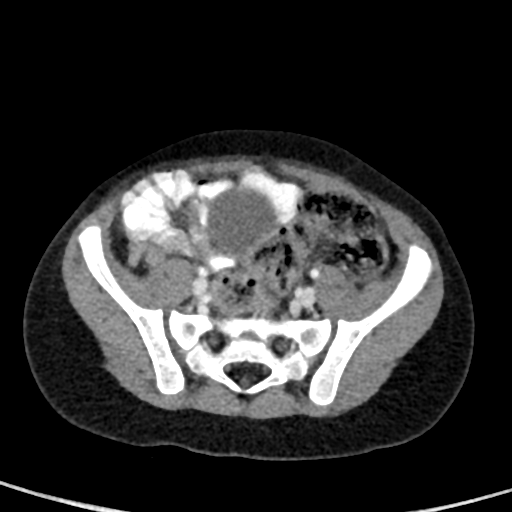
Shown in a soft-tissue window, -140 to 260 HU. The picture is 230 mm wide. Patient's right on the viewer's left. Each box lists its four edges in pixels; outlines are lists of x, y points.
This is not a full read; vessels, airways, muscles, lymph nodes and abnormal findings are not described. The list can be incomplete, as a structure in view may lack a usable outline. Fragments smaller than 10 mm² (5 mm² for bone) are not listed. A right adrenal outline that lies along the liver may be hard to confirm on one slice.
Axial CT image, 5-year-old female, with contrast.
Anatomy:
- Small bowel: outline (255, 164) (286, 182) (300, 186) (303, 192) (294, 216) (273, 230) (274, 207) (258, 189) (236, 185) (217, 192) (211, 198) (205, 221) (207, 240) (220, 254) (237, 256) (236, 266) (226, 266) (212, 273) (200, 261) (167, 253) (164, 260) (154, 265) (143, 259) (134, 267) (128, 264) (121, 204) (125, 192) (132, 185) (159, 169) (184, 168) (215, 178) (236, 176)
- Large bowel: outline (310, 189) (340, 190) (369, 203) (383, 225) (389, 261) (374, 278) (357, 282) (331, 262) (312, 257) (301, 266) (292, 289) (279, 295) (267, 285) (258, 267) (242, 265) (239, 258) (268, 234) (290, 222) (297, 214) (302, 196)
- Bladder: outline (236, 187) (249, 188) (259, 192) (271, 205) (274, 217) (270, 227) (255, 243) (240, 253) (228, 255) (220, 252) (210, 242) (207, 219) (215, 196) (224, 190)
- Rectum: outline (230, 267) (254, 267) (261, 272) (265, 285) (279, 299) (277, 307) (269, 316) (229, 315) (221, 312) (216, 307) (210, 294) (210, 286) (222, 270)
- Bone: outline (90, 226) (97, 226) (100, 229) (103, 257) (122, 291) (136, 305) (145, 309) (162, 311) (164, 334) (183, 377) (183, 387) (176, 393) (167, 394) (159, 389) (152, 359) (137, 326) (90, 271) (78, 238); outline (173, 310) (180, 314) (201, 313) (207, 316) (212, 326) (198, 336) (197, 343) (213, 357) (219, 356) (230, 345) (232, 338) (221, 328) (221, 324) (234, 319) (263, 319) (275, 324) (327, 319) (330, 333) (323, 347) (307, 359) (306, 371) (300, 378) (289, 377) (283, 383) (269, 385) (253, 393) (247, 390) (266, 379) (272, 373) (271, 368) (260, 361) (247, 359) (226, 363) (223, 373) (240, 389) (236, 391) (203, 372) (191, 370) (186, 361) (189, 351) (176, 341) (170, 331) (169, 319) with a hole (271, 333) (292, 337) (300, 349) (288, 358) (278, 360) (265, 347); outline (414, 245) (422, 249) (430, 261) (430, 270) (423, 285) (411, 299) (375, 325) (361, 339) (343, 369) (333, 399) (325, 405) (315, 403) (310, 398) (310, 384) (336, 336) (338, 321) (341, 319) (347, 322) (359, 321) (381, 307) (401, 281) (408, 262) (409, 249)
- Body surface (skin): outline (224, 128) (289, 130) (334, 142) (409, 191) (429, 209) (443, 228) (471, 295) (473, 352) (466, 378) (454, 401) (438, 422) (419, 437) (394, 447) (334, 459) (265, 461) (215, 457) (176, 448) (126, 445) (98, 437) (67, 423) (43, 398) (26, 358) (22, 324) (30, 281) (54, 235) (86, 195) (115, 172) (171, 142) (199, 132)